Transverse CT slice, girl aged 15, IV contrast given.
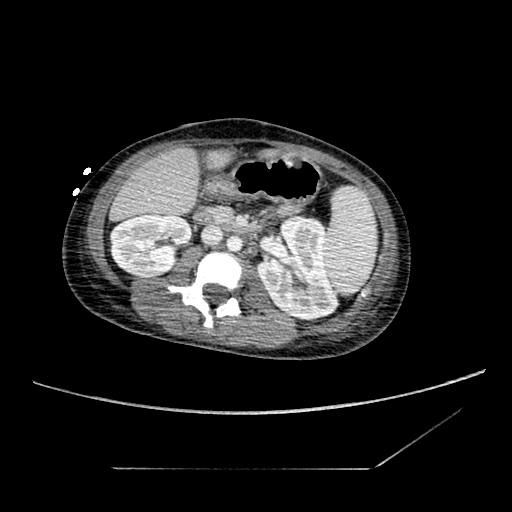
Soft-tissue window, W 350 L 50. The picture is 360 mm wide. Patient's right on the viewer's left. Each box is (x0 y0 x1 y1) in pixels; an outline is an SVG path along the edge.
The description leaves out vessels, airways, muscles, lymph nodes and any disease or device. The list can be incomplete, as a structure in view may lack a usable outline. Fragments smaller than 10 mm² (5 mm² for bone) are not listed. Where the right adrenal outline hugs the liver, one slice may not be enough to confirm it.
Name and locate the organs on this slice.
| Structure | Location |
|---|---|
| Liver | outline M175 148H195L198 152V183L193 207L185 213L145 211L111 221L109 213L112 202L125 180L152 158Z; (205 149 235 170); (258 149 281 157) |
| Right kidney | outline M145 214L178 216L188 223L191 230L189 239L176 248L174 264L164 273L151 277L136 276L124 270L113 258L110 243L111 232L116 226L130 218Z |
| Duodenum | (192 207 212 225); (222 223 258 234) |
| Pancreas | (206 205 234 222) |
| Stomach | outline M286 153H300L307 156L315 162L321 172L319 190L309 201L277 202L263 196L218 200L207 191L211 179L228 174L242 162Z |
| Left kidney | outline M296 216L315 220L324 229L323 268L337 300V306L332 312L311 319H301L280 309L271 299L258 273V264L264 261L278 262L289 271L294 269L292 254L281 228L287 220Z |
| Small bowel | (276 204 305 216) |
| Spleen | outline M342 185H355L365 193L377 225V251L371 274L363 286L347 296H342L332 286L324 265V239L331 218L330 195L335 188Z |
| Bone | outline M212 253H223L231 256L241 269L237 283L232 288L217 282H206L202 286V299L207 304V312L211 316L212 322L211 327H207L204 325L206 320L205 315L195 306L185 304L182 299L183 296L179 291L173 292L168 287L191 286L196 280L200 262L207 255Z; (216 298 239 317) |
| Body surface (skin) | outline M222 118L259 120L318 138L365 163L392 191L409 233V279L395 316L365 345L336 357L307 360L263 359L216 351L120 327L87 309L72 291L62 261L64 232L77 194L94 175L93 172L135 142L184 124Z |